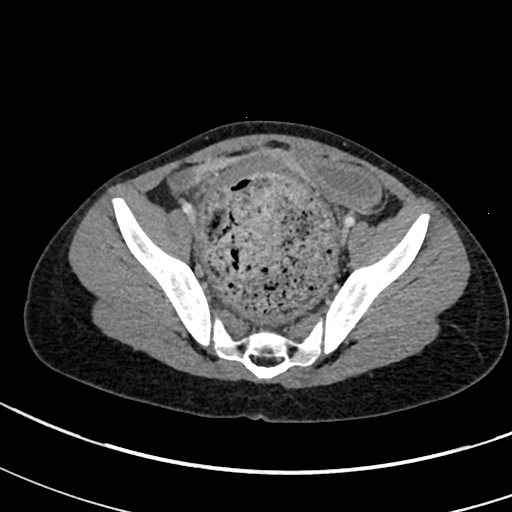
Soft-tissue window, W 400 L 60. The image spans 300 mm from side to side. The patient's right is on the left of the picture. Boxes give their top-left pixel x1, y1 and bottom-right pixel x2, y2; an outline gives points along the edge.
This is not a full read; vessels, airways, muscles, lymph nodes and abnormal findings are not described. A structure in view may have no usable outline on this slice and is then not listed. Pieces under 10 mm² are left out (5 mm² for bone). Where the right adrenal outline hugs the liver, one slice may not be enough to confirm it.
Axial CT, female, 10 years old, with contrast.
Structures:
Large intestine: x1=167 y1=165 x2=202 y2=195
Rectum: outline [257, 157, 283, 165, 315, 191, 333, 213, 339, 233, 337, 269, 323, 299, 303, 317, 275, 326, 248, 321, 218, 298, 203, 270, 196, 241, 198, 212, 206, 181, 226, 166]
Uterus and cervix: outline [263, 147, 284, 149, 299, 164, 302, 171, 296, 173, 285, 164, 268, 156, 250, 155, 252, 151]
Urinary bladder: outline [291, 148, 297, 148, 326, 160, 352, 164, 366, 169, 381, 184, 381, 200, 374, 206, 359, 207, 328, 194, 315, 183, 294, 156]
Bones: outline [114, 198, 121, 198, 125, 202, 138, 225, 156, 246, 183, 262, 191, 270, 202, 289, 209, 310, 209, 342, 206, 345, 200, 343, 187, 329, 157, 280, 127, 246, 115, 215, 112, 201]; outline [217, 319, 230, 339, 233, 342, 239, 342, 231, 348, 218, 348, 227, 356, 235, 354, 242, 358, 248, 349, 250, 336, 265, 332, 275, 334, 286, 340, 283, 344, 285, 353, 291, 362, 306, 362, 315, 354, 306, 353, 295, 345, 303, 343, 320, 321, 322, 328, 319, 344, 320, 350, 315, 359, 308, 365, 295, 364, 270, 378, 258, 377, 242, 362, 218, 355, 213, 339, 214, 324] with a hole [263, 345, 268, 345, 275, 350, 277, 349, 278, 351, 275, 354, 282, 355, 285, 360, 281, 364, 269, 368, 253, 364, 247, 356, 250, 353, 256, 354, 257, 352, 254, 348]; outline [423, 213, 429, 216, 426, 232, 411, 263, 373, 299, 338, 345, 326, 353, 324, 351, 326, 316, 346, 280, 355, 270, 372, 265, 386, 256]
Skin surface: outline [249, 120, 305, 124, 343, 136, 416, 177, 454, 210, 488, 255, 510, 300, 510, 342, 484, 377, 451, 397, 374, 419, 332, 425, 284, 426, 249, 419, 203, 419, 131, 401, 65, 377, 37, 358, 24, 330, 24, 303, 36, 262, 63, 223, 116, 174, 202, 132]